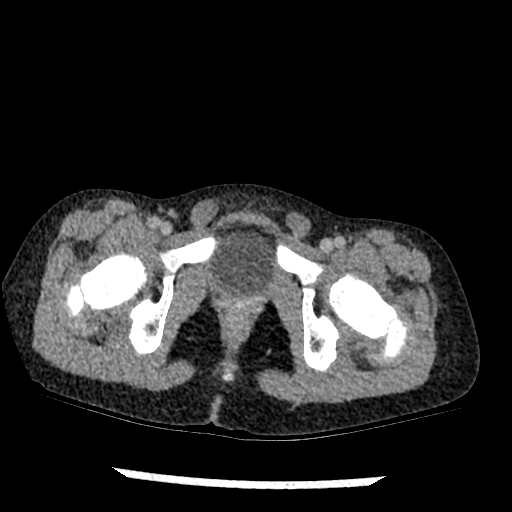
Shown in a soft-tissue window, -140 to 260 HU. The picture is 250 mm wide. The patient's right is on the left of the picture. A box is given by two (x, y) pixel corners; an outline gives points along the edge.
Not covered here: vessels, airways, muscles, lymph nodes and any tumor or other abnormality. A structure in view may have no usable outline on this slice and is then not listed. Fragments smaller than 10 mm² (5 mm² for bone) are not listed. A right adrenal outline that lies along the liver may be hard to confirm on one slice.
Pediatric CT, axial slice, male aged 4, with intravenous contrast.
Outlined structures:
[{"structure": "upper right femur", "location": ["outline (119, 253) (136, 256) (143, 263) (146, 270) (146, 282) (141, 291) (115, 307) (96, 309) (86, 303) (78, 314) (70, 314) (66, 307) (66, 297) (71, 286) (77, 284) (84, 274) (100, 262)"]},
{"structure": "gonads", "location": ["(190, 198)-(218, 228)", "(286, 212)-(310, 239)"]},
{"structure": "bladder", "location": ["outline (234, 229) (248, 229) (257, 232) (271, 244) (274, 253) (273, 270) (267, 284) (259, 291) (243, 296) (234, 295) (223, 289) (215, 282) (210, 272) (211, 257) (218, 234)"]},
{"structure": "prostate gland", "location": ["(217, 294)-(257, 313)"]},
{"structure": "rectum", "location": ["(223, 312)-(251, 343)"]},
{"structure": "upper left femur", "location": ["outline (346, 273) (354, 274) (370, 284) (406, 324) (407, 340) (402, 353) (397, 358) (387, 360) (383, 357) (387, 342) (385, 335) (378, 338) (364, 335) (344, 322) (331, 307) (328, 300) (330, 288)"]},
{"structure": "remaining bones", "location": ["outline (168, 275) (173, 276) (173, 293) (165, 317) (160, 344) (152, 352) (138, 353) (129, 338) (133, 321) (130, 317) (130, 313) (133, 308) (145, 299) (148, 299) (154, 304) (157, 303) (162, 296) (164, 278)", "outline (206, 237) (211, 237) (215, 242) (213, 250) (207, 259) (194, 263) (184, 262) (173, 272) (166, 267) (161, 257) (162, 254) (165, 254) (173, 249) (183, 247) (185, 245)", "outline (280, 245) (285, 246) (296, 254) (321, 267) (322, 270) (316, 276) (313, 282) (304, 284) (296, 273) (285, 270) (278, 263) (277, 249)", "(302, 288)-(339, 370)"]},
{"structure": "body surface (skin)", "location": ["outline (219, 184) (267, 186) (337, 214) (399, 222) (432, 237) (449, 258) (473, 319) (479, 362) (470, 387) (445, 405) (409, 415) (321, 433) (272, 436) (209, 426) (144, 421) (75, 401) (42, 386) (22, 358) (1, 300) (1, 278) (40, 217) (63, 198) (83, 190) (115, 189) (167, 197)"]}]